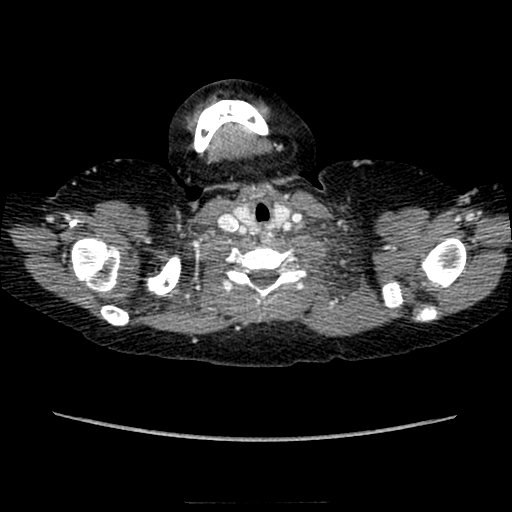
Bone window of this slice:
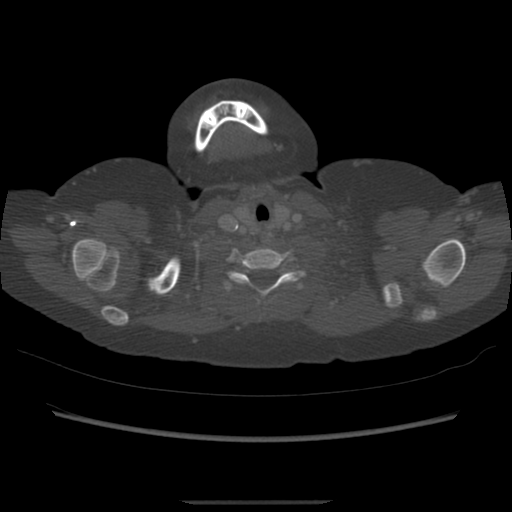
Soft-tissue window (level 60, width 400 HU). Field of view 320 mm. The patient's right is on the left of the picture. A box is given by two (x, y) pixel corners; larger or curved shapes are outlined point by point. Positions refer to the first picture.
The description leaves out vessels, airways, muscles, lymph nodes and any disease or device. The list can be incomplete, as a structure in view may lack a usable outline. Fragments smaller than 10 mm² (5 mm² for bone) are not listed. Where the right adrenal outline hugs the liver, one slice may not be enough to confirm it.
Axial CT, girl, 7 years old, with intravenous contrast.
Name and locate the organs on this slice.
Spinal canal: outline (257, 270) (272, 271) (275, 273) (276, 278) (273, 282) (269, 284) (257, 283) (251, 278) (251, 274)
Esophagus: (258, 229)-(274, 243)
Skeleton: outline (86, 238) (101, 241) (107, 246) (112, 245) (118, 252) (119, 263) (116, 270) (116, 282) (110, 289) (105, 291) (95, 289) (89, 286) (85, 279) (79, 279) (74, 271) (72, 262) (73, 247) (79, 240); outline (104, 306) (114, 306) (120, 309) (128, 315) (128, 320) (125, 323) (118, 325) (111, 323) (102, 315) (101, 310); outline (171, 258) (177, 258) (179, 263) (180, 271) (177, 282) (168, 292) (157, 297) (149, 288) (148, 281) (150, 278) (157, 276); outline (221, 100) (240, 100) (248, 103) (263, 118) (267, 127) (267, 132) (264, 134) (248, 132) (237, 122) (226, 122) (214, 132) (207, 146) (202, 151) (198, 151) (194, 146) (197, 121) (206, 108); (224, 282)-(231, 290); outline (264, 247) (268, 247) (280, 254) (287, 251) (291, 251) (289, 254) (294, 259) (287, 261) (289, 258) (286, 257) (280, 262) (279, 265) (270, 269) (250, 269) (236, 260) (229, 261) (227, 259) (231, 254) (233, 248) (236, 248) (239, 254) (243, 256) (256, 248); outline (234, 270) (244, 273) (252, 283) (256, 284) (258, 287) (262, 287) (265, 290) (276, 281) (281, 275) (281, 272) (302, 270) (305, 272) (305, 274) (293, 282) (289, 281) (281, 283) (266, 294) (262, 294) (257, 289) (249, 287) (246, 282) (242, 284) (230, 279) (227, 273) (229, 271); outline (389, 282) (395, 282) (399, 286) (401, 293) (400, 295) (402, 299) (402, 301) (398, 305) (392, 307) (386, 304) (383, 290); (418, 309)-(436, 319); outline (450, 238) (457, 239) (463, 245) (466, 257) (465, 264) (459, 275) (450, 284) (443, 287) (440, 283) (428, 278) (422, 267) (422, 264) (429, 253) (437, 245)
Outer skin contour: outline (227, 79) (254, 82) (281, 97) (309, 128) (317, 158) (322, 164) (353, 159) (390, 160) (421, 168) (459, 190) (496, 186) (510, 213) (510, 297) (504, 307) (489, 320) (461, 335) (398, 355) (281, 367) (241, 367) (109, 349) (23, 303) (1, 287) (1, 214) (14, 193) (52, 192) (80, 172) (108, 160) (163, 161) (167, 154) (170, 123) (180, 105) (203, 86)